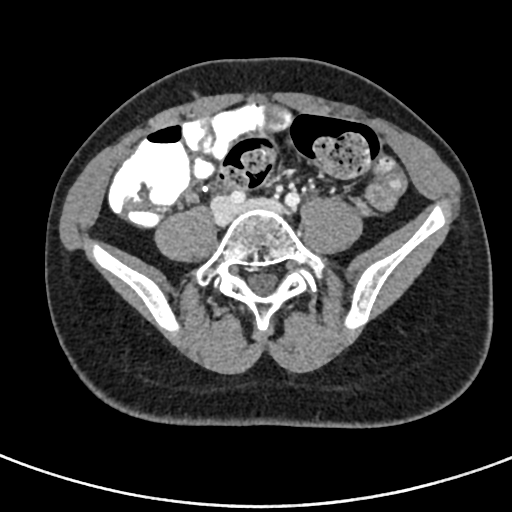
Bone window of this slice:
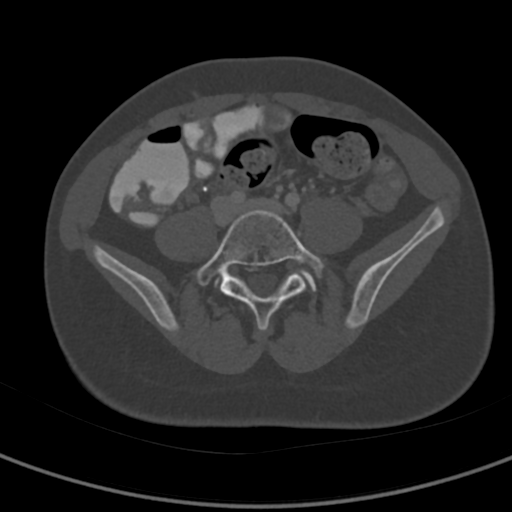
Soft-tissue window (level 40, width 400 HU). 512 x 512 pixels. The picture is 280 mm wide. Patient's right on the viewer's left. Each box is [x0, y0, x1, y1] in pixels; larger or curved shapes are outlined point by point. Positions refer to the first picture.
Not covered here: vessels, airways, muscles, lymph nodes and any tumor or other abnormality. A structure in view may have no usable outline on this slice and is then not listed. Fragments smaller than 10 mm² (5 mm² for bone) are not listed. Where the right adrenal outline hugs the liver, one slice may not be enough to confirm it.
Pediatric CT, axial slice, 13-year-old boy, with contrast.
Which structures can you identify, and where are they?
Large bowel at outline 174,122 181,125 183,144 190,159 191,185 154,227 133,227 119,219 108,206 107,192 111,179 144,135; outline 247,135 266,135 277,144 278,159 273,173 266,183 258,189 234,188 225,193 213,191 211,188 212,181 221,159 237,140; outline 300,111 355,118 376,129 383,149 402,166 408,178 407,189 392,211 379,211 364,196 373,171 348,180 337,179 294,150 287,129 294,113. The small bowel is at outline 255,94 265,96 288,108 291,114 287,126 272,134 250,132 235,138 218,160 211,175 209,190 204,195 199,195 194,186 193,167 184,141 182,123 227,110 242,104. Bone: outline 96,245 127,267 151,280 157,286 178,326 175,330 169,330 161,326 137,292 120,277 100,265 94,256 93,251 94,246; outline 256,209 277,214 323,265 319,276 310,264 292,258 266,265 232,263 227,267 229,274 243,281 252,293 261,298 276,293 294,272 304,270 313,278 315,290 304,278 305,288 280,304 270,315 264,330 258,327 256,315 245,302 220,290 219,274 205,285 199,282 197,276 198,270 215,253 232,223 240,215; outline 436,206 441,210 444,223 406,254 388,274 375,296 366,321 354,328 348,327 346,318 352,308 354,292 363,273 372,264 391,255 405,244 421,227. The body surface (skin) is at outline 266,56 295,56 328,62 360,74 384,88 451,147 473,185 491,254 491,341 487,356 469,387 454,401 426,417 367,429 280,425 200,427 155,423 127,415 92,393 70,366 56,338 46,300 44,240 54,190 74,153 121,104 159,78 208,60.